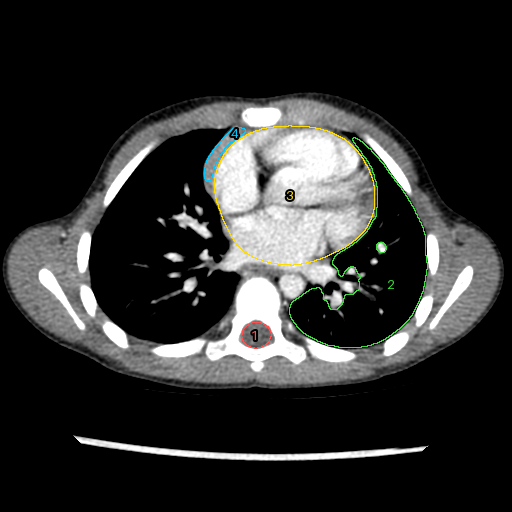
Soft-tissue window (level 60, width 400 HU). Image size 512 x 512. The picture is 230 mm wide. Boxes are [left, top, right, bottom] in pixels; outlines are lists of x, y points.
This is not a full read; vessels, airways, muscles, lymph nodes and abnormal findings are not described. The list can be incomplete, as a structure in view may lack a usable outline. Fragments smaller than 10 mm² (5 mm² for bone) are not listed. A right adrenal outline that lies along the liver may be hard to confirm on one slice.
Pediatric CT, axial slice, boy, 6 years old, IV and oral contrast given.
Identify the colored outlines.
1: spinal canal
2: left lung
3: heart
4: thymus
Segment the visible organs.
The spinal canal is at [241, 322, 271, 348]. The right lung is at outline 200,129 223,131 203,162 202,181 217,209 227,248 218,258 203,249 197,261 184,270 185,278 180,289 185,293 193,292 198,284 197,273 202,269 209,276 233,273 238,279 228,308 205,331 175,342 141,338 117,324 96,299 89,265 92,237 106,210 137,167 168,139 with a hole 182,211 206,221 212,235 204,238 190,228 182,228 174,218 with a hole 168,252 180,253 184,259 171,262 164,257; about 41.3 cm² on this slice. The left lung is at outline 353,137 362,141 379,158 413,206 425,234 427,269 419,301 399,329 371,345 338,347 303,333 291,319 289,307 303,293 319,287 329,307 336,309 345,294 352,294 359,288 360,276 354,267 349,267 340,276 332,264 334,256 355,242 376,215 374,175; about 25.7 cm² on this slice. The heart is at outline 288,125 320,128 344,138 363,158 374,185 371,219 355,240 325,257 293,265 263,261 244,252 231,237 214,192 218,164 235,141 261,128; about 36.3 cm² on this slice. Thymus at outline 235,127 244,128 245,132 231,142 224,149 215,164 211,179 206,181 204,178 204,167 208,156 221,139 232,128; about 1.3 cm² on this slice. The esophagus is at [252, 263, 280, 274]. Skeleton: outline 43,268 49,270 54,276 72,309 83,323 83,329 78,327 63,304 39,280 38,274 40,270; [77, 232, 90, 272]; [80, 285, 96, 316]; [103, 321, 127, 348]; outline 150,145 151,147 149,150 133,169 112,199 105,205 104,198 112,182 124,167 140,151; [153, 340, 204, 357]; outline 257,279 264,280 276,293 281,334 288,342 301,347 305,352 305,358 299,363 294,363 282,355 274,355 263,360 263,366 259,371 255,371 251,367 250,360 234,353 214,360 208,357 206,353 208,344 224,340 232,330 232,320 237,313 236,298 240,289 248,281 with a hole 253,319 259,319 270,327 275,338 272,344 254,349 243,345 238,340 242,327; [242, 107, 281, 126]; outline 307,339 324,346 351,352 354,356 347,361 341,362 330,362 320,359 313,355 310,351; outline 366,137 369,137 377,143 398,165 408,181 410,187 409,192 406,191 398,182 384,161 367,141; [384, 332, 408, 355]; [415, 295, 432, 326]; [428, 235, 439, 274]; outline 467,266 470,266 472,269 472,277 469,284 444,312 436,325 431,329 429,326 431,321 445,302 457,277. Outer skin contour at outline 296,92 340,96 388,121 415,149 444,200 494,242 503,266 498,295 477,325 456,342 403,371 356,385 293,390 180,388 122,375 60,345 34,327 1,286 1,252 26,228 69,210 90,185 112,145 144,116 176,102 203,96 259,97.